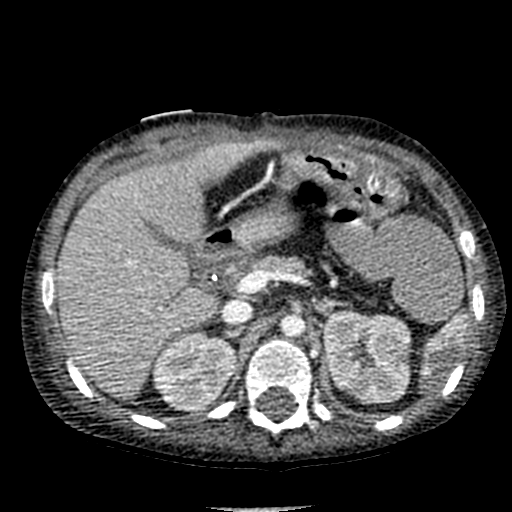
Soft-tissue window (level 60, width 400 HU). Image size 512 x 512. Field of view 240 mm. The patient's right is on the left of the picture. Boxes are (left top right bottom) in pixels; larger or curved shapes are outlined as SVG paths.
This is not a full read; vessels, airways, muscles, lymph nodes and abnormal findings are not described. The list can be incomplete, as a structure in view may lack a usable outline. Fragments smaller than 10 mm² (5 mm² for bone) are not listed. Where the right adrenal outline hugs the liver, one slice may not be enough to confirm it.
Axial CT image, male aged 4, contrast-enhanced.
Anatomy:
Liver at outline M254 140L277 142L280 147L250 155L202 189L206 224L196 239L181 242L159 221L149 216L139 219V229L148 241L184 253L189 264V284L214 296L218 308L211 317L182 328L165 339L135 397L124 400L104 392L91 381L76 359L59 313L58 260L76 214L99 187L118 176L175 160L208 146Z. Gallbladder at (141 219 169 243). The right kidney is at outline M191 332H201L227 342L235 353V365L223 390L213 403L198 410H181L167 404L162 398L153 382V369L158 356L168 344Z. The duodenum is at (193 227 242 265). Right adrenal gland: (222 325 241 337). The stomach is at (233 198 296 247); outline M306 145L340 146L379 161L401 180L404 189L402 203L388 215H377L344 203L316 180L300 181L292 188H285L281 183L284 156L289 150Z. The pancreas is at (244 255 307 275). Spinal canal at (262 393 293 420). Large intestine at outline M307 181L320 186L335 201L370 218L381 219L409 212L440 227L454 245L461 262L464 295L458 308L441 323L422 324L411 318L392 298V277L372 283L361 278L329 246L325 237V220L305 214L296 205L295 190Z. The left adrenal gland is at (314 298 337 314). Left kidney: outline M337 311L386 314L405 323L410 333L409 380L400 398L366 404L352 399L335 385L325 354L324 327Z. Spleen: outline M462 309L465 310L468 316L467 337L463 350L445 379L435 389L428 393H421L418 390V383L423 345Z. The bones are at (42 272 53 307); (67 361 92 396); (132 414 163 427); (209 402 233 417); outline M275 340L285 341L298 348L306 359L310 375L306 409L308 417L317 422V426L313 429L303 422L296 427H285L274 432L255 424L250 417L249 409L252 406L246 381L250 363L261 346Z with a hole M269 385H285L294 394L299 404L296 412L279 424L270 421L254 406L256 397Z; (315 404 329 419); (376 416 401 429); (443 366 462 394); (460 232 474 256); (472 286 483 319). Skin surface at outline M175 110L362 116L387 124L413 138L441 162L481 215L495 246L507 290L506 309L487 363L468 397L450 418L429 431L363 453L285 463H228L165 455L95 437L70 426L54 412L30 373L21 333L23 278L36 228L62 181L87 152L148 116Z.